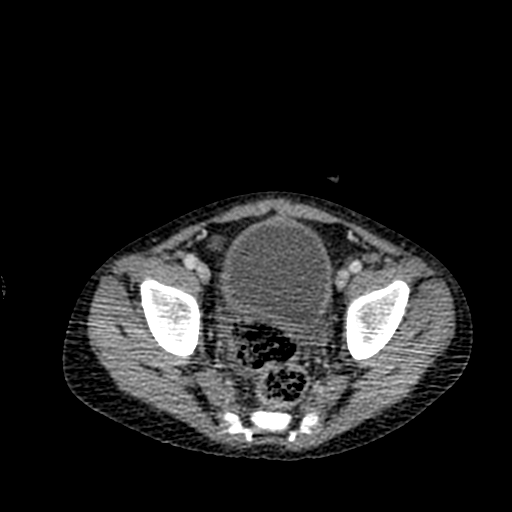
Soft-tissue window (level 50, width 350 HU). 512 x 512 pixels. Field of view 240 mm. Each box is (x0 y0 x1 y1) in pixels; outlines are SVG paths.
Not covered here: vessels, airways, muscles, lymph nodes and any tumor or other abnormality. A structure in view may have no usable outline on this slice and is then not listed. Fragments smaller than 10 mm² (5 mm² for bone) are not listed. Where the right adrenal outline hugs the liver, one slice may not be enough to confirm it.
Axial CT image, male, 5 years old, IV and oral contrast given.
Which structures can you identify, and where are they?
Urinary bladder at outline M272 219L294 222L311 231L321 242L327 257V299L317 321L308 329L287 327L247 313L224 295L225 263L233 242L248 228Z. The large intestine is at outline M240 317L260 318L285 329L297 341L298 354L294 358L272 361L259 373L253 375L238 372L228 358L227 334L231 324Z. The rectum is at (256 362 309 410). The bones are at outline M148 279L180 290L195 300L199 312V333L197 343L188 355L179 356L167 351L152 334L141 303V285Z; (225 413 251 440); (252 411 289 429); (301 414 317 432); outline M396 280L404 282L409 289L404 312L397 327L377 352L368 358L356 359L350 353L347 345L348 309L361 296L385 288Z. The skin surface is at outline M272 190L310 194L351 208L419 244L450 271L466 298L473 331L469 359L453 385L412 420L375 441L342 453L301 460L226 457L183 449L129 429L83 403L66 381L62 352L72 309L92 274L129 242L186 212L230 196Z.